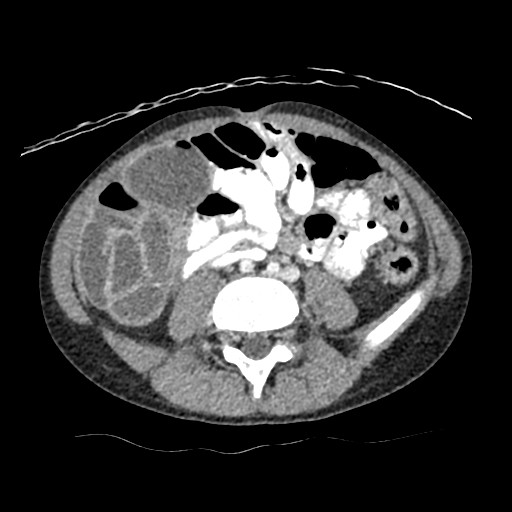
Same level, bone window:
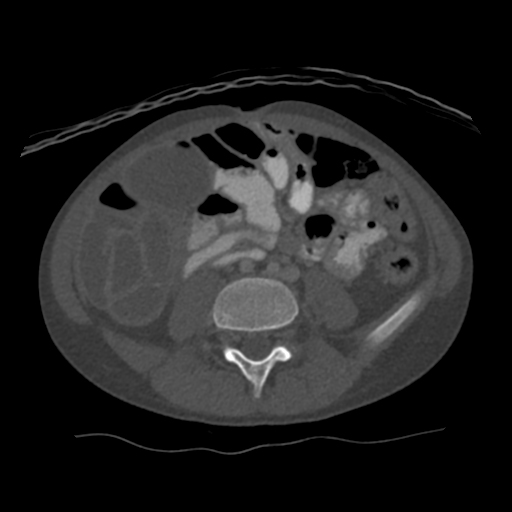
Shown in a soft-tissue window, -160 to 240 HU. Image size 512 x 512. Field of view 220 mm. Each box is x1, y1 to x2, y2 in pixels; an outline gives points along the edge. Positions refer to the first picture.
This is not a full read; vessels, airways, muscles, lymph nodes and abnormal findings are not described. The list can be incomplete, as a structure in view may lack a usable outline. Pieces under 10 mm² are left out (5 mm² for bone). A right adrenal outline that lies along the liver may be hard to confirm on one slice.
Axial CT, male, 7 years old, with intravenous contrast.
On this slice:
Large intestine: outline [177, 137, 184, 138, 199, 151, 212, 172, 211, 184, 203, 197, 176, 212, 169, 222, 169, 268, 161, 315, 150, 323, 125, 326, 115, 321, 108, 311, 96, 306, 83, 289, 76, 260, 80, 228, 92, 201, 113, 176, 148, 148]; outline [320, 135, 368, 150, 408, 196, 418, 225, 417, 236, 405, 243, 418, 263, 418, 271, 412, 281, 390, 284, 378, 275, 370, 248, 386, 240, 399, 246, 402, 244, 396, 241, 391, 229, 374, 216, 373, 201, 361, 185, 340, 184, 325, 190, 315, 187, 309, 167, 313, 163, 316, 138]. The small intestine is at outline [237, 120, 278, 123, 311, 133, 314, 142, 307, 170, 315, 190, 323, 192, 341, 186, 355, 187, 368, 197, 372, 217, 387, 230, 387, 237, 367, 248, 367, 266, 358, 278, 343, 280, 318, 261, 271, 251, 261, 261, 245, 258, 217, 270, 204, 268, 167, 300, 172, 223, 180, 212, 209, 194, 214, 180, 213, 168, 187, 136]. Skeleton at outline [245, 277, 273, 278, 285, 285, 294, 295, 298, 307, 293, 320, 275, 329, 252, 332, 218, 328, 211, 312, 219, 292, 226, 285]; outline [278, 344, 284, 345, 291, 352, 292, 356, 286, 361, 275, 362, 265, 379, 259, 397, 254, 397, 253, 384, 246, 378, 236, 364, 226, 360, 223, 354, 224, 347, 227, 345, 239, 350, 248, 358, 253, 360, 260, 360, 264, 358, 272, 348]; outline [417, 292, 421, 293, 420, 300, 414, 310, 386, 338, 376, 345, 370, 345, 370, 341, 366, 339, 369, 333]. Outer skin contour at outline [281, 101, 314, 104, 347, 119, 402, 158, 453, 214, 466, 237, 472, 267, 467, 307, 455, 337, 428, 370, 404, 387, 365, 405, 308, 422, 280, 425, 198, 422, 151, 411, 105, 391, 64, 356, 44, 318, 40, 300, 40, 262, 46, 238, 58, 213, 111, 153, 157, 118, 199, 105, 250, 110].